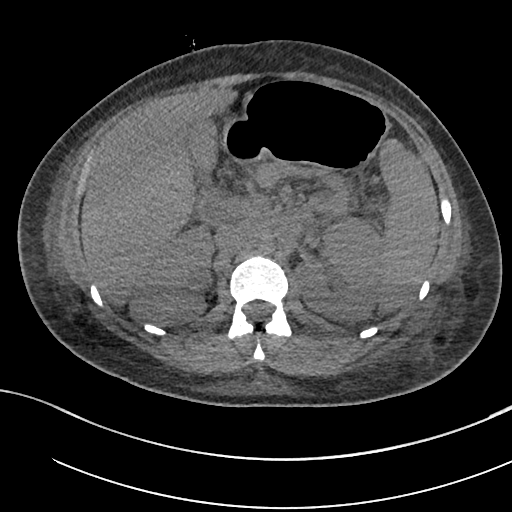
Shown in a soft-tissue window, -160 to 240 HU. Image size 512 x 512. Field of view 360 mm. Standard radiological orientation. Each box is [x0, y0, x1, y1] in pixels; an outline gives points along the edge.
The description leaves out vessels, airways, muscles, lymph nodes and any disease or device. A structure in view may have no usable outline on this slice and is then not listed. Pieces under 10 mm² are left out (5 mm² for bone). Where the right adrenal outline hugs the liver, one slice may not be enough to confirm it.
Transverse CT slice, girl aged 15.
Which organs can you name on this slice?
Liver, right kidney, gallbladder, duodenum, pancreas, stomach, spinal canal, small intestine, left kidney and spleen.
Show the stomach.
Outline 276,79 325,84 379,106 387,115 389,126 372,160 352,171 289,162 237,163 231,160 224,146 227,124 244,114 248,100 261,85.
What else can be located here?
Liver: outline 212,88 230,89 235,97 222,110 196,119 187,128 186,149 196,184 191,212 174,236 141,268 126,301 114,305 106,299 92,277 83,241 83,203 98,152 116,125 137,108 167,96
Right kidney: outline 196,225 207,228 214,245 211,286 205,295 206,312 191,323 173,328 138,321 129,305 140,274 166,245
Gallbladder: [188, 120, 218, 187]
Duodenum: outline 211,186 225,188 230,192 221,200 221,208 228,217 233,219 240,219 241,223 239,225 225,224 211,228 193,218 192,212 196,203 198,191 202,189 207,189; [269, 213, 313, 225]
Pancreas: [222, 196, 260, 217]
Spinal canal: [242, 300, 275, 320]
Small intestine: outline 257,164 292,164 320,168 340,174 348,182 351,205 344,213 319,218 315,218 315,213 312,210 297,211 307,200 321,193 326,188 326,184 320,179 284,177 275,188 263,188 256,183 248,169 250,166
Left kidney: outline 349,218 371,225 379,235 382,250 377,304 368,318 353,324 333,321 311,310 302,299 296,275 299,265 316,250 328,225
Spleen: outline 391,139 398,140 418,156 427,169 436,197 438,237 433,259 415,295 398,309 380,315 384,229 391,201 381,172 380,153 382,146
Bones: outline 87,159 92,159 93,165 89,169 85,179 85,189 81,193 78,193 77,188 79,176 82,171 81,168; [91, 286, 101, 304]; [145, 325, 164, 334]; outline 259,256 277,264 287,281 287,290 280,301 290,334 279,336 266,330 266,325 272,320 272,314 277,307 265,299 255,297 240,308 245,320 252,326 252,330 231,338 228,334 237,303 230,291 232,274 243,262; [254, 344, 263, 359]; [360, 328, 376, 337]; [420, 282, 429, 298]; [442, 200, 450, 222]
Skin surface: outline 262,40 301,40 330,46 360,56 392,74 416,94 445,127 485,195 501,250 501,289 497,306 475,348 452,371 422,389 372,403 335,407 218,407 193,403 141,389 87,363 52,334 32,304 18,257 18,218 28,183 54,143 105,96 157,64 194,50